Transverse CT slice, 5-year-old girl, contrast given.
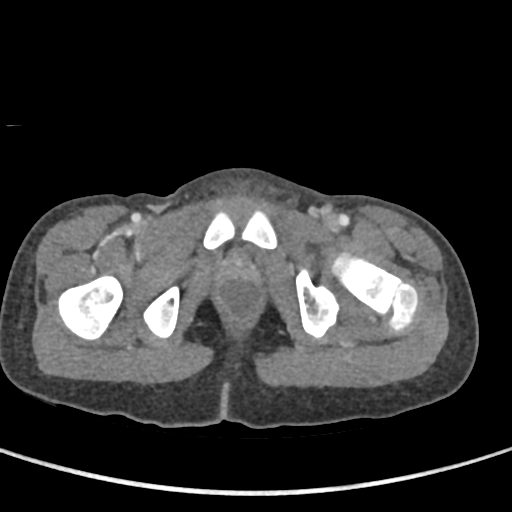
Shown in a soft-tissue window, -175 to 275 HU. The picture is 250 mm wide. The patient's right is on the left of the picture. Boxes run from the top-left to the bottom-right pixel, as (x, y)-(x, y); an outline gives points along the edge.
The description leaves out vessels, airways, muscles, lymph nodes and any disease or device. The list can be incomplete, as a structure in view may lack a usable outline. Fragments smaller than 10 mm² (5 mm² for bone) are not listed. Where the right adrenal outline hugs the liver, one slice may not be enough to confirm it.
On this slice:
Rectum: (216, 272)-(264, 322); 4.6 cm²
Right proximal femur: outline (106, 275) (113, 276) (118, 280) (122, 290) (122, 300) (104, 333) (93, 340) (85, 339) (65, 325) (59, 314) (58, 301) (61, 294) (67, 289); 7.1 cm²
Left proximal femur: outline (345, 252) (374, 264) (414, 288) (418, 296) (418, 304) (413, 318) (405, 327) (394, 329) (391, 326) (389, 322) (394, 314) (391, 307) (384, 314) (376, 311) (354, 297) (334, 276) (331, 271) (332, 264) (340, 254); 8.3 cm²
Other bones: (144, 287)-(179, 337); (204, 214)-(233, 249); (243, 212)-(275, 248); (296, 271)-(337, 337)
Skin surface: outline (226, 168) (264, 170) (321, 192) (386, 200) (415, 212) (431, 223) (459, 258) (476, 309) (477, 352) (463, 384) (439, 401) (384, 418) (271, 429) (254, 429) (232, 423) (166, 428) (46, 403) (25, 394) (1, 375) (1, 287) (25, 236) (45, 213) (69, 200) (91, 195) (162, 194) (199, 176)